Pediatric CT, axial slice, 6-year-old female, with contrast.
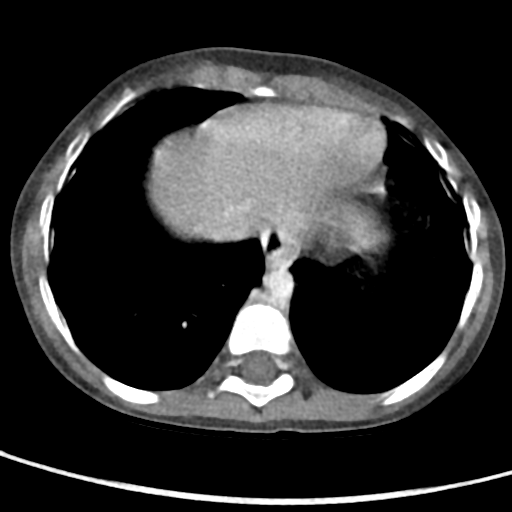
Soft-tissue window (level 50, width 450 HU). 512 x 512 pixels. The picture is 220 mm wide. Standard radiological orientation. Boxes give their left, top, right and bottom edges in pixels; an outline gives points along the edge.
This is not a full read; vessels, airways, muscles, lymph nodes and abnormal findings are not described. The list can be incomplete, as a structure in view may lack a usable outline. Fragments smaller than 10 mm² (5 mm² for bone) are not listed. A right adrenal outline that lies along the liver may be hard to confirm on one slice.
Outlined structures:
[{"structure": "right lung", "location": ["outline (185, 88) (235, 94) (237, 98) (199, 121) (161, 131) (140, 146) (116, 186) (111, 196) (113, 200) (110, 198) (106, 204) (111, 211) (114, 236) (122, 240) (130, 258) (145, 263) (255, 241) (261, 255) (262, 270) (258, 282) (250, 288) (235, 312) (227, 336) (204, 371) (181, 387) (144, 389) (107, 373) (76, 342) (50, 283) (56, 237) (54, 210) (57, 199) (64, 194) (96, 137) (140, 102) (155, 94)"], "area": "58.5 cm²"},
{"structure": "liver", "location": ["outline (191, 131) (200, 131) (236, 152) (293, 176) (344, 190) (372, 214) (381, 229) (381, 240) (369, 249) (355, 250) (323, 233) (305, 231) (294, 234) (276, 225) (238, 239) (209, 238) (178, 231) (154, 204) (151, 173) (159, 146) (172, 136)"], "area": "29.5 cm²"},
{"structure": "heart", "location": ["outline (280, 102) (340, 108) (373, 118) (381, 125) (384, 135) (384, 147) (378, 162) (371, 171) (354, 181) (329, 183) (272, 165) (213, 138) (204, 129) (208, 119) (225, 108)"], "area": "19.3 cm²"},
{"structure": "spinal canal", "location": ["left=242, top=352, right=275, bottom=384"]},
{"structure": "esophagus", "location": ["left=263, top=228, right=287, bottom=260"], "area": "1.1 cm²"},
{"structure": "left lung", "location": ["outline (393, 134) (427, 160) (445, 195) (456, 208) (461, 209) (461, 239) (469, 263) (469, 279) (451, 334) (426, 365) (388, 389) (347, 391) (323, 381) (298, 346) (291, 317) (300, 282) (293, 268) (304, 261) (314, 262) (339, 274) (369, 298) (393, 290) (399, 282) (406, 282) (412, 273) (420, 269) (422, 260) (428, 260) (432, 267) (434, 265) (438, 257) (426, 251) (424, 245) (437, 237) (434, 230) (442, 221) (435, 205) (422, 189) (406, 177) (404, 170) (392, 167) (390, 136)"], "area": "36.9 cm²"},
{"structure": "bones", "location": ["left=40, top=195, right=52, bottom=248", "outline (41, 278) (43, 278) (47, 283) (57, 309) (59, 318) (61, 322) (66, 326) (73, 345) (77, 350) (75, 350) (69, 344) (48, 313) (40, 290)", "outline (84, 139) (85, 141) (79, 152) (68, 167) (65, 176) (61, 180) (60, 177) (66, 167) (68, 159) (76, 152)", "left=103, top=94, right=133, bottom=123", "outline (106, 377) (126, 386) (155, 394) (157, 396) (157, 401) (152, 403) (136, 403) (125, 400) (114, 393) (106, 385) (104, 381)", "outline (283, 374) (289, 375) (292, 379) (292, 385) (289, 390) (270, 399) (260, 406) (253, 404) (241, 394) (219, 388) (229, 376) (235, 376) (247, 384) (266, 387) (272, 384)", "left=229, top=304, right=290, bottom=354", "left=253, top=87, right=274, bottom=95", "outline (441, 356) (443, 357) (442, 364) (423, 386) (399, 401) (387, 404) (384, 403) (384, 401) (391, 395) (390, 393) (387, 395) (385, 394) (391, 392) (418, 374)", "outline (426, 141) (428, 142) (437, 156) (440, 158) (442, 157) (442, 154) (436, 144) (438, 144) (443, 149) (446, 155) (447, 164) (451, 169) (450, 171) (439, 163) (427, 147)", "outline (465, 197) (467, 199) (470, 211) (472, 213) (473, 212) (472, 201) (474, 201) (479, 208) (480, 212) (480, 224) (476, 230) (475, 257) (481, 265) (482, 280) (481, 286) (471, 310) (464, 323) (460, 325) (462, 311) (470, 289) (474, 266) (477, 261) (472, 257) (472, 237) (470, 232) (471, 227) (464, 204)"]},
{"structure": "skin surface", "location": ["outline (216, 46) (314, 56) (348, 66) (387, 84) (413, 101) (439, 125) (481, 180) (497, 213) (509, 260) (499, 308) (487, 340) (468, 371) (451, 388) (411, 415) (376, 427) (325, 433) (240, 433) (149, 421) (115, 410) (79, 389) (56, 369) (34, 337) (16, 290) (10, 257) (14, 210) (32, 170) (71, 119) (118, 75) (151, 58)"]}]